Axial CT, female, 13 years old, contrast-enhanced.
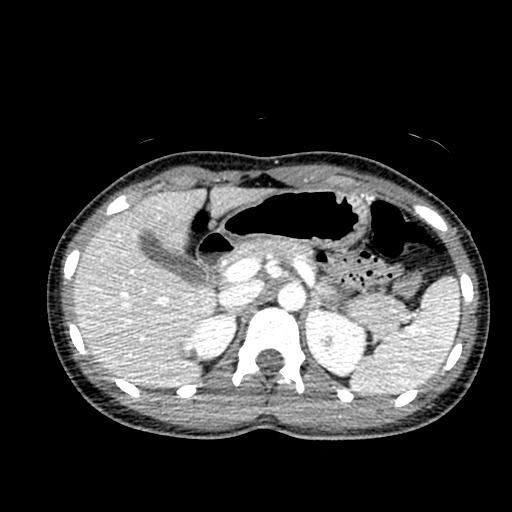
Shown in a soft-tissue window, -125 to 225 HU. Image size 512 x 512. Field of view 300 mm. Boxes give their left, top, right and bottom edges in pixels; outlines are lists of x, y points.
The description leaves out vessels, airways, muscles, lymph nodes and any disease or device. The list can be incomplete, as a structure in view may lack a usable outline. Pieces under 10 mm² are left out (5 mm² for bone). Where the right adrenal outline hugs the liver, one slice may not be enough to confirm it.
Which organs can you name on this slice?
Liver, gallbladder, right kidney, large intestine, duodenum, stomach, pancreas, spinal canal, left kidney, left adrenal gland, small intestine and spleen.
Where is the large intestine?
Outline (201, 208) (204, 209) (209, 215) (207, 222) (208, 231) (197, 241) (193, 249) (194, 254) (192, 254) (188, 252) (190, 227) (194, 215); outline (376, 199) (387, 200) (398, 205) (408, 219) (424, 226) (440, 241) (438, 249) (431, 249) (424, 244) (412, 244) (407, 255) (393, 261) (385, 259) (378, 254) (369, 242) (370, 204); left=391, top=265, right=426, bottom=301.
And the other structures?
Liver: outline (192, 188) (206, 190) (201, 206) (192, 215) (188, 230) (186, 252) (197, 262) (164, 246) (150, 226) (138, 230) (137, 242) (148, 260) (192, 288) (215, 291) (217, 306) (214, 312) (197, 320) (181, 344) (182, 356) (201, 365) (201, 376) (196, 382) (175, 387) (137, 385) (106, 370) (89, 352) (76, 307) (73, 285) (76, 272) (96, 233) (112, 218) (130, 210) (148, 196); outline (215, 187) (233, 187) (243, 189) (276, 189) (261, 196) (255, 201) (241, 203) (218, 217) (214, 217) (211, 213) (211, 191)
Gallbladder: outline (142, 228) (151, 229) (157, 241) (166, 250) (195, 263) (203, 271) (205, 286) (203, 288) (194, 287) (182, 277) (169, 271) (158, 261) (147, 257) (143, 252) (139, 241) (139, 232)
Right kidney: left=183, top=313, right=236, bottom=360
Duodenum: outline (215, 229) (223, 230) (229, 234) (238, 244) (238, 248) (233, 253) (222, 258) (219, 262) (221, 273) (224, 279) (224, 283) (219, 287) (212, 287) (207, 284) (205, 272) (195, 253) (196, 247) (202, 238)
Stomach: outline (288, 188) (332, 189) (362, 197) (370, 211) (364, 236) (347, 247) (321, 248) (275, 236) (254, 236) (238, 241) (219, 227) (221, 218) (235, 208)
Pancreas: outline (253, 238) (286, 239) (300, 242) (311, 247) (317, 266) (317, 272) (314, 273) (308, 259) (302, 254) (295, 255) (291, 259) (280, 258) (275, 254) (268, 252) (262, 255) (249, 254) (234, 261) (226, 267) (223, 268) (221, 266) (221, 261) (234, 254) (239, 249) (242, 242); left=314, top=282, right=340, bottom=311; left=349, top=292, right=411, bottom=337
Spinal canal: left=255, top=349, right=284, bottom=374
Left kidney: outline (320, 309) (329, 310) (356, 322) (365, 331) (366, 343) (363, 356) (355, 369) (348, 375) (337, 375) (319, 364) (308, 347) (306, 319) (311, 311)
Left adrenal gland: left=310, top=290, right=320, bottom=310
Small intestine: outline (366, 235) (368, 235) (367, 240) (370, 248) (378, 256) (388, 262) (401, 261) (404, 267) (401, 274) (391, 282) (389, 291) (368, 291) (355, 298) (345, 300) (335, 285) (316, 280) (318, 265) (314, 251) (321, 249) (335, 253) (350, 252) (361, 244)
Spleen: outline (445, 275) (455, 276) (458, 281) (459, 320) (451, 347) (437, 371) (423, 384) (403, 393) (352, 390) (350, 380) (364, 357) (372, 355) (383, 340) (414, 320) (425, 291)
Bones: left=64, top=250, right=79, bottom=278; left=69, top=324, right=86, bottom=353; left=107, top=196, right=128, bottom=214; left=115, top=378, right=139, bottom=397; left=177, top=385, right=195, bottom=398; outline (267, 308) (277, 308) (289, 314) (297, 324) (299, 345) (304, 355) (299, 366) (299, 375) (304, 388) (300, 393) (293, 380) (288, 383) (279, 382) (279, 380) (284, 379) (280, 370) (285, 365) (285, 358) (272, 347) (264, 348) (257, 353) (255, 363) (258, 369) (255, 372) (244, 374) (237, 385) (232, 381) (238, 368) (238, 352) (244, 344) (250, 321) (256, 313); left=337, top=389, right=353, bottom=402; left=395, top=390, right=417, bottom=406; outline (417, 206) (423, 206) (435, 212) (444, 222) (446, 229) (443, 231) (428, 222) (416, 211); left=445, top=344, right=461, bottom=369; left=460, top=274, right=473, bottom=301
Skin surface: outline (188, 150) (222, 150) (257, 157) (314, 150) (348, 152) (382, 162) (440, 198) (471, 233) (489, 285) (487, 344) (475, 378) (461, 400) (442, 417) (423, 427) (357, 439) (301, 438) (284, 428) (256, 428) (222, 438) (178, 437) (127, 427) (90, 405) (64, 371) (48, 328) (46, 282) (54, 249) (73, 218) (118, 177) (159, 156)